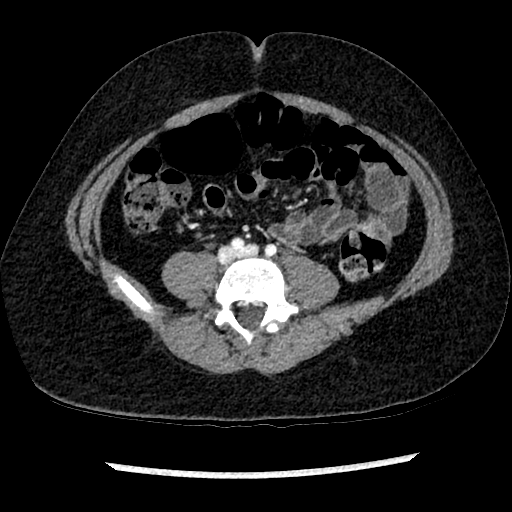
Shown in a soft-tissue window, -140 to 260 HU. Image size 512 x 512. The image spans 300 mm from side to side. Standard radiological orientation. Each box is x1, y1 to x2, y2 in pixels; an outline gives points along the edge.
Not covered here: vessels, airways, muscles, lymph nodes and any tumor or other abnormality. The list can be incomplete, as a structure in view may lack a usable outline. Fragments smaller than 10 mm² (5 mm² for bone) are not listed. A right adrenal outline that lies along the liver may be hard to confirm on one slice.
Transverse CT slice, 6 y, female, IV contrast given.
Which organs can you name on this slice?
Large bowel and small bowel.
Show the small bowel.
At x1=201 y1=181 x2=227 y2=214; outline [321, 115, 333, 116, 364, 131, 407, 171, 411, 183, 406, 229, 389, 249, 381, 237, 353, 225, 344, 229, 334, 241, 311, 245, 286, 243, 266, 229, 271, 223, 284, 221, 293, 210, 315, 208, 319, 198, 327, 193, 319, 183, 271, 182, 268, 185, 271, 196, 263, 200, 246, 200, 239, 195, 235, 184, 239, 171, 255, 170, 266, 158, 279, 159, 308, 144].
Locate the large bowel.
Outline [261, 90, 274, 94, 304, 113, 306, 129, 303, 139, 284, 151, 246, 146, 241, 151, 238, 166, 226, 174, 203, 176, 185, 171, 192, 188, 187, 203, 179, 209, 167, 210, 147, 235, 136, 237, 129, 233, 121, 202, 126, 167, 133, 156, 146, 146, 153, 146, 159, 152, 160, 140, 169, 127, 237, 104]; x1=338 y1=228 x2=387 y2=282.
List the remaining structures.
Bone: outline [116, 276, 121, 276, 144, 298, 151, 307, 149, 311, 141, 309, 123, 292, 118, 286, 118, 283, 114, 280]; outline [246, 258, 261, 259, 274, 264, 281, 274, 285, 300, 297, 307, 297, 311, 291, 313, 285, 321, 273, 319, 272, 321, 278, 328, 271, 332, 266, 329, 267, 324, 260, 325, 267, 309, 264, 301, 255, 303, 251, 301, 246, 303, 244, 300, 233, 301, 229, 309, 236, 321, 252, 335, 249, 342, 228, 322, 225, 321, 220, 325, 215, 322, 218, 312, 223, 308, 216, 298, 222, 278, 231, 265]
Body surface (skin): outline [217, 31, 235, 32, 256, 40, 281, 32, 306, 32, 361, 46, 412, 80, 436, 105, 458, 136, 491, 197, 510, 248, 510, 298, 491, 346, 470, 369, 443, 389, 412, 403, 359, 415, 226, 422, 128, 419, 91, 413, 58, 401, 33, 380, 1, 298, 0, 271, 1, 248, 28, 196, 81, 109, 117, 71, 166, 42]